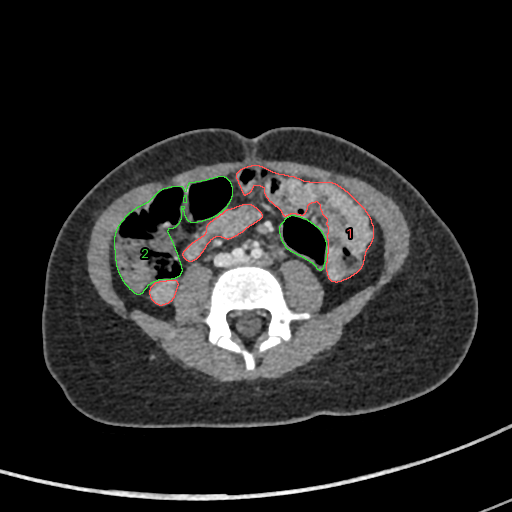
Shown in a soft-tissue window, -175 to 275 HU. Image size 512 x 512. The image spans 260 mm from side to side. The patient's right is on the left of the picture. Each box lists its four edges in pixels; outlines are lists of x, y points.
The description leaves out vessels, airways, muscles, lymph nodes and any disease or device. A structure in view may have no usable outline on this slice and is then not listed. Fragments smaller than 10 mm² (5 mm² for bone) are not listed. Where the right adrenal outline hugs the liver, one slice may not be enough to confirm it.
Axial CT, 4 y, girl, contrast given.
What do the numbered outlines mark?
1: small intestine
2: large intestine
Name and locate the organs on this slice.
- Large intestine: outline (217, 176) (224, 176) (231, 183) (232, 196) (227, 206) (217, 215) (197, 222) (188, 221) (182, 209) (179, 223) (167, 231) (181, 264) (180, 275) (159, 279) (142, 293) (134, 293) (124, 283) (116, 266) (114, 236) (120, 222) (163, 188) (182, 186) (185, 191) (189, 182); left=279, top=215, right=326, bottom=270
- Small intestine: left=149, top=280, right=178, bottom=305; outline (242, 204) (253, 205) (261, 212) (262, 217) (231, 238) (227, 239) (220, 236) (214, 237) (196, 259) (188, 261) (183, 257) (183, 251) (192, 242) (205, 233) (206, 226) (210, 221) (225, 210); outline (251, 165) (304, 181) (332, 182) (347, 191) (365, 209) (373, 225) (373, 238) (361, 268) (346, 279) (331, 281) (326, 271) (327, 219) (320, 205) (312, 202) (303, 215) (291, 213) (284, 216) (268, 200) (263, 187) (254, 185) (244, 195) (236, 173)
- Bones: outline (242, 267) (257, 267) (270, 273) (279, 284) (287, 309) (293, 314) (309, 315) (306, 318) (291, 319) (288, 323) (289, 338) (285, 340) (281, 337) (279, 343) (261, 351) (260, 345) (269, 337) (268, 329) (272, 317) (270, 311) (264, 307) (229, 310) (225, 315) (231, 334) (229, 338) (241, 350) (252, 356) (254, 363) (252, 369) (246, 367) (246, 360) (240, 351) (233, 351) (210, 341) (210, 326) (206, 322) (211, 298) (218, 282) (227, 272)
- Skin surface: outline (289, 126) (334, 134) (375, 155) (412, 184) (450, 229) (469, 264) (478, 307) (473, 339) (461, 363) (441, 385) (411, 401) (362, 415) (319, 417) (284, 426) (137, 429) (107, 425) (84, 415) (69, 401) (50, 373) (42, 345) (46, 270) (54, 242) (69, 214) (112, 169) (165, 138) (202, 128) (257, 134)